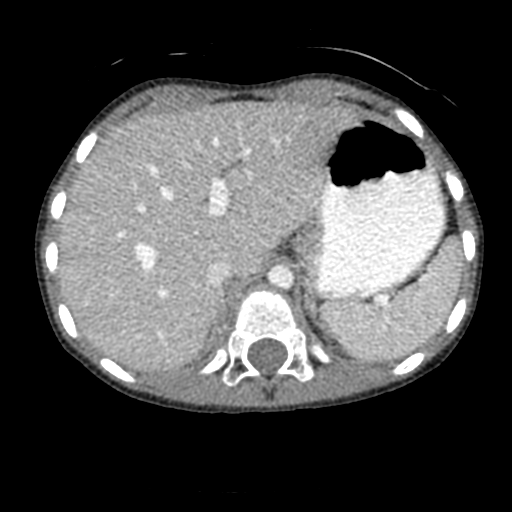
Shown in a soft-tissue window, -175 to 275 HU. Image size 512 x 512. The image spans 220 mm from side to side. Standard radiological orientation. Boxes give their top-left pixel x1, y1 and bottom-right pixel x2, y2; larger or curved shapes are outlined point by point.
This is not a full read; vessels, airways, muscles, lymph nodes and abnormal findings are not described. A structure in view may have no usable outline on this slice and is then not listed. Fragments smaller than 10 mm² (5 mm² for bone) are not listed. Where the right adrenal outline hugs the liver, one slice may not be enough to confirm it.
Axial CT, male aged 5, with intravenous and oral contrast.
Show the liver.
Outline [252, 101, 342, 106, 357, 116, 342, 123, 325, 146, 321, 187, 310, 215, 263, 259, 258, 273, 225, 287, 215, 319, 196, 357, 181, 367, 164, 371, 139, 371, 124, 365, 86, 338, 62, 291, 62, 222, 78, 174, 93, 152, 115, 130, 138, 116]; area 94.9 cm².
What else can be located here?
- Vertebral canal: x1=249 y1=341 x2=286 y2=371
- Left adrenal: x1=304 y1=294 x2=316 y2=318
- Stomach: outline [363, 118, 394, 124, 426, 148, 443, 191, 445, 228, 423, 264, 399, 286, 364, 298, 323, 298, 309, 290, 306, 273, 312, 226, 325, 184, 326, 155, 337, 133, 349, 123]; area 35.8 cm²
- Spleen: outline [451, 235, 457, 236, 462, 246, 461, 280, 451, 309, 431, 336, 412, 352, 386, 361, 359, 359, 347, 352, 323, 322, 320, 316, 322, 303, 345, 301, 384, 306, 401, 289, 419, 279]; area 15.5 cm²
- Bone: x1=45 y1=242 x2=58 y2=271; x1=51 y1=192 x2=66 y2=218; x1=58 y1=304 x2=77 y2=337; x1=76 y1=133 x2=96 y2=162; x1=100 y1=358 x2=133 y2=381; x1=202 y1=349 x2=226 y2=373; outline [256, 291, 278, 294, 285, 300, 295, 326, 305, 337, 306, 363, 313, 372, 309, 379, 302, 381, 290, 373, 278, 373, 287, 359, 286, 346, 275, 338, 262, 337, 249, 345, 246, 356, 258, 375, 246, 375, 232, 385, 223, 380, 224, 372, 231, 363, 228, 342, 236, 329, 240, 308, 243, 301]; x1=313 y1=345 x2=328 y2=361; x1=394 y1=353 x2=423 y2=374; x1=396 y1=110 x2=422 y2=137; x1=446 y1=172 x2=463 y2=200; x1=446 y1=299 x2=465 y2=332; x1=462 y1=230 x2=475 y2=260
- Body surface (skin): outline [320, 72, 357, 78, 405, 102, 437, 137, 463, 174, 482, 222, 483, 264, 475, 309, 458, 343, 436, 367, 402, 387, 360, 401, 320, 408, 255, 413, 193, 412, 141, 401, 106, 384, 77, 361, 57, 338, 44, 307, 36, 274, 35, 236, 42, 202, 54, 175, 80, 134, 113, 99, 148, 80, 188, 77, 247, 84]